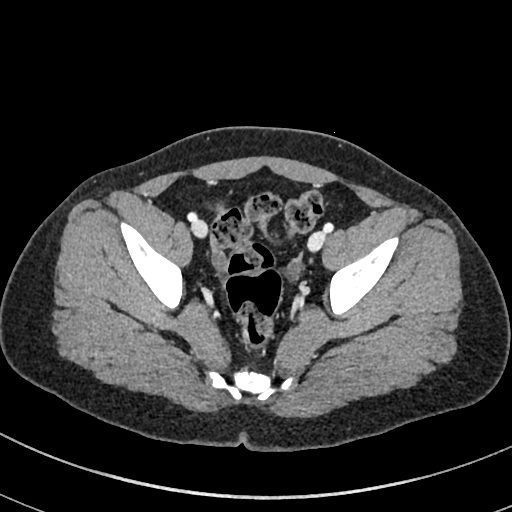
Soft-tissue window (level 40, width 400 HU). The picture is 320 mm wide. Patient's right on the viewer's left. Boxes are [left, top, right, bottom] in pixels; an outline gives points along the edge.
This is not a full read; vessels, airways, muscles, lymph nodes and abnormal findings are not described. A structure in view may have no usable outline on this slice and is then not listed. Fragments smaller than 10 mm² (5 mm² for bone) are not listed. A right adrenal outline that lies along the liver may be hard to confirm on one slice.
Axial CT, girl, 10 years old, contrast given.
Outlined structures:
| Organ or tissue | Where |
|---|---|
| Large intestine | outline 313,188 321,194 325,214 310,232 303,235 292,232 284,221 283,209 254,224 251,239 270,248 283,278 283,296 278,310 270,319 233,315 226,300 224,283 230,249 211,230 209,223 217,214 209,211 206,203 226,198 228,207 243,206 248,197 263,191 272,191 286,201 |
| Gonads (ovaries) | [210, 249, 226, 272]; [285, 257, 301, 284] |
| Rectum | [236, 317, 274, 349] |
| Skeleton | outline 123,223 131,226 156,252 179,268 182,278 182,291 179,302 175,307 171,308 164,304 137,270 121,231; outline 211,372 215,372 218,374 227,386 235,388 237,387 235,379 236,374 242,372 247,372 248,374 251,372 261,374 269,379 269,387 273,391 265,399 262,400 258,398 258,396 261,393 260,392 254,393 239,387 237,389 241,396 238,399 236,399 227,388 215,387 212,384 213,380 210,376; [282, 378, 291, 389]; outline 395,237 398,240 397,245 378,280 349,309 340,314 334,313 330,302 330,283 335,273 366,256 386,240 |
| Outer skin contour | outline 227,126 295,128 341,138 423,185 455,213 488,260 510,310 510,361 485,396 461,409 375,437 333,447 268,455 243,447 153,441 80,411 30,383 13,369 0,349 1,290 38,227 79,185 95,174 136,160 192,134 |